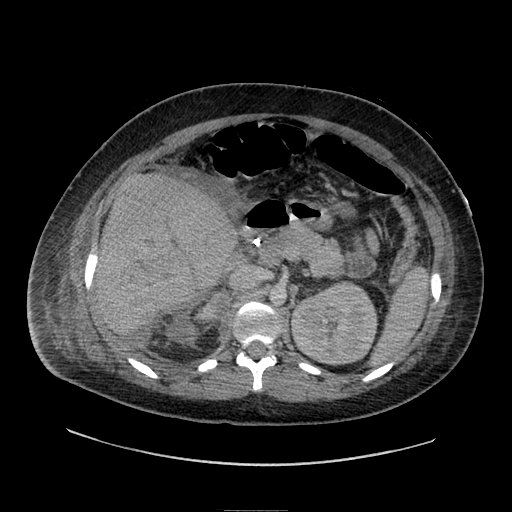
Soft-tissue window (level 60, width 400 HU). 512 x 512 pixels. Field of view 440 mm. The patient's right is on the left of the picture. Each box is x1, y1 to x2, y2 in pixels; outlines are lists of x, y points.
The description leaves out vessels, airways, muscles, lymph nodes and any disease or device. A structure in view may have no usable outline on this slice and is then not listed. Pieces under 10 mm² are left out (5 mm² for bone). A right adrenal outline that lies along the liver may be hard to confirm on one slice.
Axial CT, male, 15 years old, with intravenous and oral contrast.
Structures:
- Spinal canal: x1=247 y1=342 x2=264 y2=358
- Liver: outline [144, 172, 174, 176, 215, 199, 233, 224, 238, 253, 244, 259, 183, 307, 154, 317, 134, 332, 117, 334, 105, 324, 97, 306, 98, 255, 106, 218, 120, 183, 129, 175]; about 123.4 cm² on this slice
- Spleen: outline [414, 266, 422, 266, 429, 277, 427, 300, 422, 320, 410, 340, 397, 354, 378, 365, 372, 365, 371, 356, 386, 325, 395, 290, 403, 276]; about 22.0 cm² on this slice
- Stomach: x1=287 y1=198 x2=356 y2=230; about 10.8 cm² on this slice
- Pancreas: outline [291, 226, 307, 228, 320, 234, 326, 240, 334, 242, 344, 260, 342, 270, 333, 275, 314, 276, 306, 264, 301, 251, 295, 246, 288, 247, 278, 261, 270, 261, 263, 249, 265, 239, 271, 234]; about 17.8 cm² on this slice
- Duodenum: outline [270, 197, 282, 198, 285, 200, 287, 213, 291, 221, 287, 225, 267, 233, 264, 236, 261, 243, 261, 250, 265, 261, 260, 263, 250, 255, 242, 243, 239, 227, 243, 215, 252, 205, 262, 199]; about 14.5 cm² on this slice
- Small intestine: x1=346 y1=227 x2=379 y2=278; about 9.9 cm² on this slice
- Large intestine: outline [257, 120, 284, 121, 315, 134, 335, 134, 387, 165, 405, 182, 407, 189, 403, 198, 415, 220, 420, 243, 411, 265, 393, 285, 389, 285, 388, 277, 405, 240, 405, 227, 387, 196, 369, 191, 308, 151, 290, 165, 246, 178, 226, 177, 207, 166, 201, 147, 210, 134, 226, 126]; about 69.6 cm² on this slice
- Right adrenal gland: outline [221, 288, 227, 290, 231, 300, 230, 308, 221, 330, 220, 325, 218, 323, 211, 324, 209, 320, 198, 320, 198, 314, 204, 308, 208, 300]; about 6.1 cm² on this slice
- Right kidney: x1=164 y1=312 x2=197 y2=345; about 6.0 cm² on this slice
- Left kidney: outline [345, 282, 360, 287, 369, 297, 377, 319, 376, 331, 367, 352, 361, 358, 341, 365, 322, 363, 304, 354, 297, 346, 291, 330, 292, 313, 302, 300]; about 41.0 cm² on this slice
- Skeleton: x1=85 y1=254 x2=97 y2=287; outline [129, 358, 146, 365, 157, 376, 151, 377, 138, 370, 130, 363]; x1=198 y1=359 x2=216 y2=371; outline [241, 352, 255, 363, 257, 363, 264, 357, 273, 356, 275, 358, 275, 362, 273, 365, 268, 366, 262, 372, 262, 383, 259, 389, 254, 389, 253, 387, 253, 375, 251, 370, 245, 366, 241, 366, 236, 360]; x1=238 y1=301 x2=273 y2=315; outline [253, 334, 268, 336, 272, 339, 269, 343, 265, 343, 259, 339, 253, 339, 244, 344, 242, 341]; outline [301, 363, 306, 363, 313, 366, 319, 370, 319, 373, 314, 374, 302, 369, 299, 365]; outline [389, 363, 392, 365, 386, 372, 372, 379, 366, 381, 364, 380, 364, 378, 374, 370]; x1=431 y1=274 x2=440 y2=300
- Outer skin contour: outline [233, 82, 323, 88, 376, 102, 400, 116, 429, 141, 465, 196, 483, 260, 483, 297, 479, 318, 471, 341, 457, 364, 417, 397, 375, 415, 334, 423, 199, 423, 156, 415, 107, 399, 57, 377, 38, 357, 26, 316, 28, 276, 42, 231, 72, 179, 102, 143, 141, 109, 181, 92]